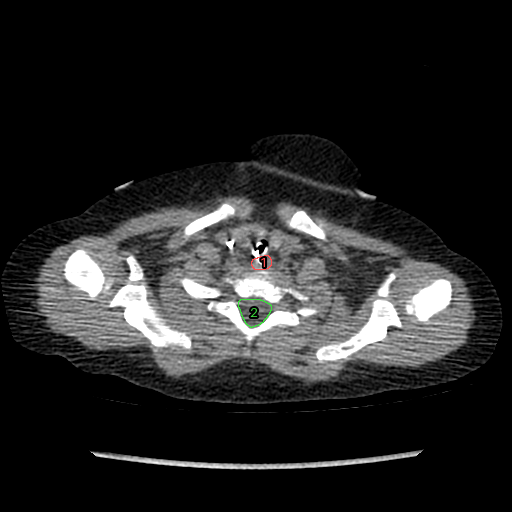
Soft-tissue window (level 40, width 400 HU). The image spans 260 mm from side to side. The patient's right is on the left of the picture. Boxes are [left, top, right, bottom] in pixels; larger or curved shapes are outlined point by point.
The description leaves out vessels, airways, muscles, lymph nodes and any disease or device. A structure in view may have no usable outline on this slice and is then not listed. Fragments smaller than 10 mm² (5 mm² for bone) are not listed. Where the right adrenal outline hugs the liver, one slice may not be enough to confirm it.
Axial CT, girl, 2 years old.
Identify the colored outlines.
1: esophagus
2: spinal canal
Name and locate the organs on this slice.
[{"structure": "spinal canal", "location": ["[238, 299, 271, 327]"]},
{"structure": "esophagus", "location": ["[251, 255, 271, 269]"]},
{"structure": "bones", "location": ["[65, 250, 104, 297]", "outline 128,284 137,286 142,285 144,287 146,291 145,299 160,323 172,331 185,335 190,342 188,348 173,342 161,346 154,345 139,329 126,321 123,314 126,308 123,305 110,305 115,295", "[127, 256, 142, 280]", "outline 184,279 191,280 207,288 214,289 219,294 214,297 194,297 185,289 182,283", "outline 224,204 231,206 233,208 233,213 229,213 219,220 193,233 187,234 185,232 186,227 193,221 217,211", "outline 231,301 235,304 238,309 241,320 250,329 258,327 275,311 289,312 291,314 294,313 298,318 298,323 294,325 276,324 265,330 260,331 256,335 253,335 250,339 248,339 247,335 237,327 226,315 218,311 211,310 208,307 211,302 224,303", "outline 231,276 237,276 243,280 246,278 257,278 260,280 263,279 273,286 287,288 295,291 301,294 304,298 300,299 288,291 286,291 277,301 272,302 261,295 256,295 253,293 247,296 242,296 235,291 230,283 226,281", "outline 298,211 304,212 321,229 324,234 322,238 290,225 293,215", "[298, 309, 314, 315]", "outline 376,300 385,300 389,302 393,306 401,325 388,325 386,327 385,337 375,342 367,343 345,357 320,360 316,354 321,348 339,345 348,341 360,332 369,321 374,307 374,302", "[378, 274, 394, 296]", "outline 437,280 446,280 449,282 451,288 449,302 442,309 432,314 425,321 422,321 417,317 414,311 409,313 406,307 412,304 412,298 420,290 431,285"]},
{"structure": "skin surface", "location": ["outline 283,133 309,133 335,143 353,161 370,192 424,222 452,249 484,272 497,294 501,321 493,348 477,369 454,381 422,389 346,400 237,405 169,397 117,377 84,371 59,357 28,349 18,341 1,299 1,266 30,233 81,212 128,182 198,164 231,160 244,154 260,139"]}]